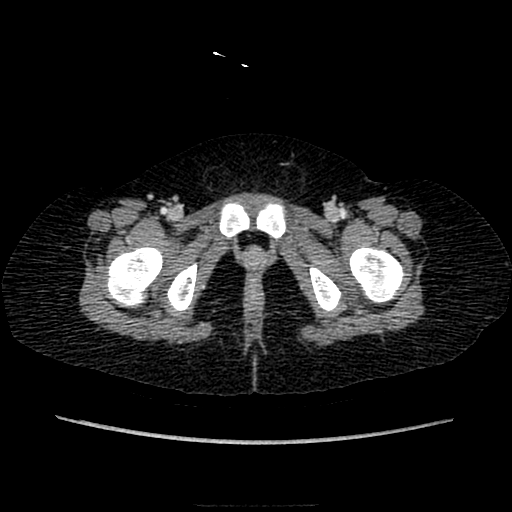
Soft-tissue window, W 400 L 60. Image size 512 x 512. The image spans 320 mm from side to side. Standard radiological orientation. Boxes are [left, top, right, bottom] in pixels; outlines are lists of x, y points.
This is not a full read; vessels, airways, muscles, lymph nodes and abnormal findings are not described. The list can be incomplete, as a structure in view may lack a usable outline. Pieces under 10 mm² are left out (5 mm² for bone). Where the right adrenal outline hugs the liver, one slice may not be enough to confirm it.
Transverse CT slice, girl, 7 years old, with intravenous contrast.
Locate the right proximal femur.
Outline 146,247 153,248 159,253 161,267 154,278 144,287 141,293 143,301 139,305 128,306 120,303 112,296 108,289 110,265 119,256.
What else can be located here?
Rectum: [248, 276, 259, 301]
Left proximal femur: outline 361,248 383,251 396,259 400,264 402,268 402,279 397,291 389,299 382,302 375,302 369,299 363,287 352,273 350,258 356,250
Other bones: outline 193,265 197,267 196,280 194,283 192,299 185,309 177,310 171,304 168,298 168,290 176,276; outline 230,203 236,203 243,208 243,210 249,218 249,226 246,229 242,229 231,236 227,236 221,232 220,222 222,218 223,208; outline 269,204 277,204 281,206 282,210 285,229 283,233 277,238 266,231 258,228 256,223 259,213 262,210 264,210; outline 310,268 316,268 319,270 329,278 339,290 340,297 337,305 333,309 326,310 322,308 318,303 315,297 311,281 309,272
Skin surface: outline 241,133 297,138 346,158 376,180 423,179 440,184 462,197 490,224 510,252 510,297 503,312 466,350 445,363 337,389 290,395 183,393 67,365 29,349 17,339 1,297 1,272 27,228 51,202 83,186 119,186 200,142